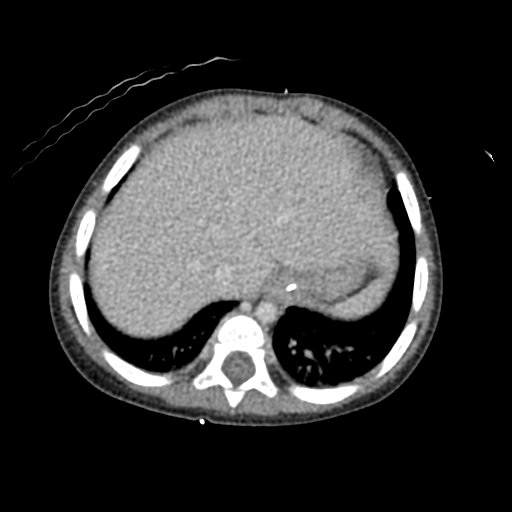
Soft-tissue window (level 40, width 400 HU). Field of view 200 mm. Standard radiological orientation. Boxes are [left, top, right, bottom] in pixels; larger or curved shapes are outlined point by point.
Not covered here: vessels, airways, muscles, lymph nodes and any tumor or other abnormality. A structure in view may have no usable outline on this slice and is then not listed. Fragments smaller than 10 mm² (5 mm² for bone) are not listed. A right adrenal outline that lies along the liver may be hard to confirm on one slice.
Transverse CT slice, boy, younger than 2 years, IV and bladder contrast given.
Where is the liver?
Outline 251,115 301,118 327,130 353,150 353,184 359,200 373,212 386,214 395,230 398,258 393,282 382,274 374,274 365,261 317,271 299,271 277,263 258,294 227,293 218,296 170,333 140,339 118,330 98,307 88,281 92,238 103,213 144,156 173,130 195,122; 68.7 cm².
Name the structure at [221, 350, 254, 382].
Spinal canal.
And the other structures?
Right lung: outline 90,302 93,304 102,319 115,332 132,341 138,342 138,344 136,346 131,344 128,346 125,345 119,350 112,347 101,336 92,320 88,306; outline 220,302 227,303 229,307 227,310 214,317 215,324 210,334 201,346 196,349 190,344 185,345 180,339 180,334 185,327 202,310 212,304; 2.8 cm²
Esophagus: [268, 270, 300, 301]; 1.2 cm²
Left lung: outline 393,189 401,197 415,246 411,302 405,323 387,353 364,373 335,384 300,381 284,369 276,356 272,345 274,328 286,310 293,306 332,320 354,322 382,305 396,279 400,262 399,233 387,203 388,193; 14.7 cm²
Stomach: [300, 263, 367, 303]; 2.7 cm²
Spleen: outline 380,276 384,277 388,281 389,287 378,305 368,313 356,318 349,319 337,317 327,311 327,309 331,305 337,304 353,296 361,291 374,279; 2.0 cm²
Heart: [355, 149, 386, 211]; 2.1 cm²
Bones: [70, 274, 88, 331]; [76, 211, 95, 255]; [103, 146, 138, 190]; outline 105,352 114,355 142,372 152,376 159,376 165,378 168,383 159,386 145,386 134,383 120,374 108,362 104,355; outline 240,315 251,318 261,330 264,341 259,347 264,352 263,361 267,375 276,392 270,397 253,387 245,390 240,400 232,406 226,396 226,389 222,385 218,383 200,389 195,386 194,381 212,360 215,352 214,346 220,342 218,332 221,327 230,318 with a hole 235,349 248,352 256,368 255,374 240,386 238,392 228,389 231,384 220,370 225,356; [293, 386, 356, 404]; outline 411,323 415,325 415,330 404,352 388,370 381,375 378,375 382,368 384,360 402,332; outline 400,173 404,174 409,182 418,205 420,218 419,231 417,231 414,228 410,221 402,194 399,189 397,176; [413, 258, 427, 310]
Skin surface: outline 227,87 308,93 351,105 382,124 400,142 420,178 441,257 442,289 438,317 432,337 415,368 394,391 369,406 323,420 279,426 240,426 180,418 127,403 95,387 71,363 57,337 49,301 53,254 65,220 91,174 109,150 150,113 182,97